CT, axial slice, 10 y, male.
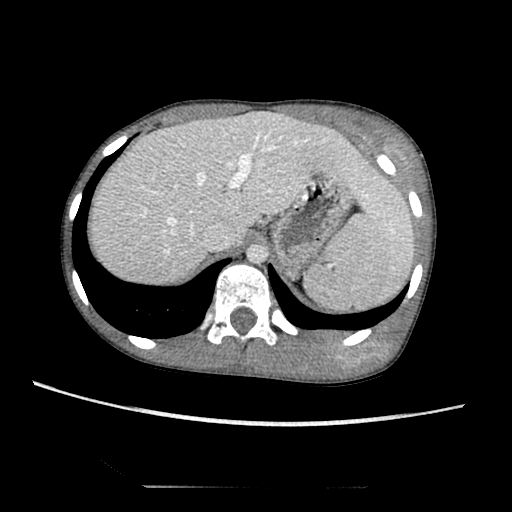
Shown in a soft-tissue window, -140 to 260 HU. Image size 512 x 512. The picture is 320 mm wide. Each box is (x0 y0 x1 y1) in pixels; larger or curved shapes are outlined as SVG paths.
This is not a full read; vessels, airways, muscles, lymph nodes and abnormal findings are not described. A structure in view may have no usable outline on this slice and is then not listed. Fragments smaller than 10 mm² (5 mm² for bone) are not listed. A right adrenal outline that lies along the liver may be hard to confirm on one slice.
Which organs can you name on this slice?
Vertebral canal, right lung, left lung, liver, spleen and stomach.
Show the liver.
Outline M254 111L276 112L338 132L404 199L411 220L412 262L404 283L389 298L380 299L392 260L387 237L379 223L358 204L344 184L322 171L307 181L282 212L260 218L248 228L238 244L211 251L191 270L170 283L154 284L124 278L98 259L89 237L92 200L105 175L136 141L160 128Z.
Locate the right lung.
Outline M116 152L118 155L97 180L87 208L85 239L91 257L114 278L153 288H178L213 264L225 261L215 278L203 318L184 333L143 337L119 329L96 310L76 270L72 235L84 190L100 163Z.
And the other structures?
- Vertebral canal: (230 307 255 332)
- Left lung: outline M271 268L300 304L320 314L330 316L361 314L385 306L398 297H400V301L388 315L368 327H360L358 329H339L336 327H315L309 329L307 327H301L295 325L282 310L270 280L269 270Z
- Spleen: outline M358 212H364L377 224L389 247V262L378 298L372 306L363 310L356 307L348 310L324 307L305 292L302 284L304 273Z
- Stomach: outline M320 174L336 179L351 203L340 227L294 280L285 272L279 261L270 224L279 219Z
- Bone: (69 194 80 219); (72 272 87 304); (103 136 126 155); (129 336 155 349); (203 314 211 328); outline M235 265H246L256 269L267 282L270 301L267 311L268 325L276 338L272 344H269L262 337L250 336L242 339L255 325L258 317L250 307L245 305L236 306L229 314L230 323L237 333L236 336L224 335L219 343H214L208 339V333L215 323L218 279L224 270Z; outline M276 310H279L283 317L296 329L297 332L295 334H291L284 331L272 321V315Z; outline M367 329L370 330V333L360 342L353 345H345L343 343V341L352 334Z; (377 155 395 174); outline M419 264L422 268V274L416 290L410 297H408L407 294L410 286L411 276L415 267Z; (409 191 422 216)
- Body surface (skin): outline M204 98L252 102L313 98L357 104L395 122L418 146L427 166L435 203L437 228L433 264L411 334L396 360L379 375L358 383L317 387L167 371L145 365L118 351L98 334L77 308L64 276L62 225L68 199L82 173L104 142L127 125L168 104Z